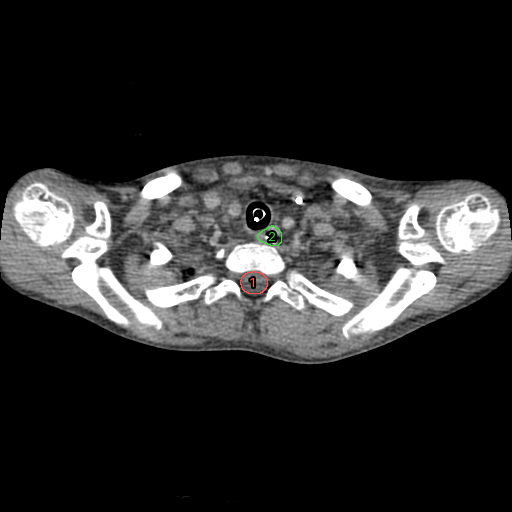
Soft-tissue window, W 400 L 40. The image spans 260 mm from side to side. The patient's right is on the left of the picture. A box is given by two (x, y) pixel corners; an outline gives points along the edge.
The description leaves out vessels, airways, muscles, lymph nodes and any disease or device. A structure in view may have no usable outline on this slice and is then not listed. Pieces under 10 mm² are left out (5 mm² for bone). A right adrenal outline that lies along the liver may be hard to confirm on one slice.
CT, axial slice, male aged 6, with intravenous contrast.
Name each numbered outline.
1: spinal canal
2: esophagus
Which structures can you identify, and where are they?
Spinal canal: (240, 271)-(267, 293)
Esophagus: (257, 225)-(281, 245)
Bones: (15, 184)-(73, 245); outline (98, 202) (104, 204) (109, 215) (109, 233) (104, 239) (105, 250) (96, 258) (95, 265) (98, 268) (107, 269) (130, 296) (148, 308) (160, 322) (158, 327) (141, 322) (129, 305) (100, 277) (97, 280) (99, 292) (126, 321) (121, 323) (111, 319) (72, 278) (74, 269) (81, 261) (77, 257) (64, 256) (64, 252) (77, 240) (88, 234) (88, 227) (96, 219) (95, 205); (142, 173)-(179, 198); outline (202, 276) (209, 276) (212, 279) (209, 285) (211, 288) (217, 286) (225, 280) (230, 280) (237, 285) (239, 291) (237, 293) (229, 293) (208, 302) (206, 300) (206, 291) (203, 290) (192, 299) (188, 299) (167, 307) (155, 305) (147, 295) (149, 290) (181, 284); (150, 245)-(170, 265); (227, 244)-(283, 273); outline (292, 273) (297, 273) (320, 289) (346, 300) (351, 305) (349, 309) (340, 315) (332, 314) (311, 302) (295, 289) (294, 291) (298, 295) (302, 304) (300, 308) (294, 307) (277, 294) (267, 297) (269, 289) (275, 283) (282, 282) (288, 284); (333, 179)-(370, 205); (338, 257)-(356, 278); outline (403, 268) (409, 271) (409, 277) (392, 294) (389, 300) (390, 305) (394, 305) (405, 295) (410, 288) (411, 279) (420, 271) (430, 272) (435, 277) (433, 287) (407, 305) (389, 324) (378, 329) (368, 330) (355, 338) (346, 334) (343, 330) (346, 324) (367, 307) (385, 289) (394, 275); outline (412, 206) (415, 206) (417, 208) (416, 221) (423, 233) (421, 236) (411, 237) (407, 241) (411, 244) (426, 244) (430, 246) (439, 255) (441, 259) (439, 261) (428, 261) (421, 264) (415, 264) (403, 255) (400, 251) (400, 246) (403, 242) (400, 236) (400, 223) (405, 213); (437, 197)-(498, 251)
Skin surface: outline (227, 155) (301, 159) (402, 180) (468, 179) (482, 182) (497, 191) (510, 210) (510, 280) (478, 301) (389, 343) (336, 361) (313, 364) (288, 362) (246, 351) (181, 351) (147, 345) (26, 297) (1, 282) (1, 209) (13, 185) (29, 172) (55, 169) (85, 178) (119, 181) (182, 162)